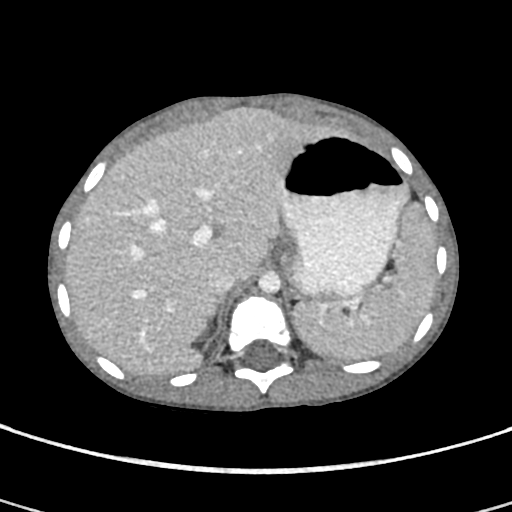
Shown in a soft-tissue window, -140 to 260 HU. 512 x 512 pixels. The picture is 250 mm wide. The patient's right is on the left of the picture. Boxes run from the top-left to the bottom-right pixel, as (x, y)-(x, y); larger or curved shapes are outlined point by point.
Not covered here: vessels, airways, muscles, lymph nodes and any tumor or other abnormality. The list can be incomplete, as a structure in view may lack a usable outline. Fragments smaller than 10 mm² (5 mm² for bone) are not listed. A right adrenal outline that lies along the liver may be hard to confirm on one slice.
Axial CT image, 5 y, boy, contrast given.
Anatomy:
- Liver: outline (244, 106) (265, 108) (312, 124) (332, 122) (346, 128) (349, 133) (318, 135) (301, 143) (291, 154) (280, 182) (279, 237) (249, 278) (217, 298) (190, 344) (201, 355) (199, 365) (192, 371) (172, 376) (127, 371) (92, 350) (76, 326) (65, 283) (74, 218) (110, 165) (137, 144) (167, 130); area 101.7 cm²
- Right adrenal: outline (226, 294) (228, 295) (221, 315) (221, 331) (217, 337) (209, 342) (205, 352) (202, 352) (200, 349) (201, 346) (207, 338) (214, 333) (216, 328) (216, 322) (214, 321) (210, 323) (210, 318) (214, 312) (219, 298); area 1.1 cm²
- Vertebral canal: outline (259, 339) (265, 339) (272, 342) (277, 349) (279, 355) (277, 362) (271, 368) (265, 371) (257, 371) (252, 369) (244, 358) (244, 351) (246, 346) (250, 342)
- Stomach: outline (330, 134) (352, 136) (379, 149) (397, 166) (410, 190) (410, 198) (399, 215) (399, 234) (381, 271) (360, 293) (342, 301) (313, 297) (294, 287) (291, 269) (293, 243) (282, 220) (281, 185) (292, 155) (303, 144); area 39.3 cm²
- Pancreas: (281, 252)-(291, 285)
- Left adrenal: (282, 288)-(296, 310)
- Spleen: outline (412, 201) (420, 203) (438, 229) (435, 263) (439, 282) (431, 307) (405, 343) (388, 355) (347, 362) (332, 362) (320, 357) (296, 335) (290, 320) (293, 307) (300, 299) (310, 297) (337, 302) (356, 310) (372, 286) (388, 284) (396, 267) (395, 248) (400, 235) (401, 214); area 26.2 cm²
- Bone: (58, 222)-(70, 248); (58, 285)-(69, 315); (84, 163)-(104, 191); (98, 358)-(123, 378); (171, 374)-(195, 386); outline (252, 296) (261, 297) (273, 302) (280, 309) (289, 336) (286, 344) (281, 345) (266, 338) (256, 338) (239, 351) (231, 347) (229, 338) (233, 313) (240, 303); outline (282, 364) (286, 364) (289, 366) (291, 368) (291, 371) (273, 380) (264, 392) (262, 392) (251, 380) (238, 377) (235, 373) (237, 370) (242, 368) (248, 368) (257, 372) (264, 373); (344, 361)-(378, 373); (392, 148)-(411, 173); (414, 314)-(432, 341); (425, 196)-(438, 220); (437, 247)-(446, 273)
- Body surface (skin): outline (278, 92) (321, 98) (368, 116) (400, 140) (429, 175) (451, 219) (459, 256) (455, 298) (443, 330) (406, 371) (386, 385) (358, 397) (325, 405) (284, 406) (253, 412) (217, 411) (161, 405) (119, 393) (99, 379) (74, 354) (52, 307) (48, 289) (48, 248) (54, 222) (64, 201) (96, 155) (137, 120) (171, 104) (200, 96) (245, 97)